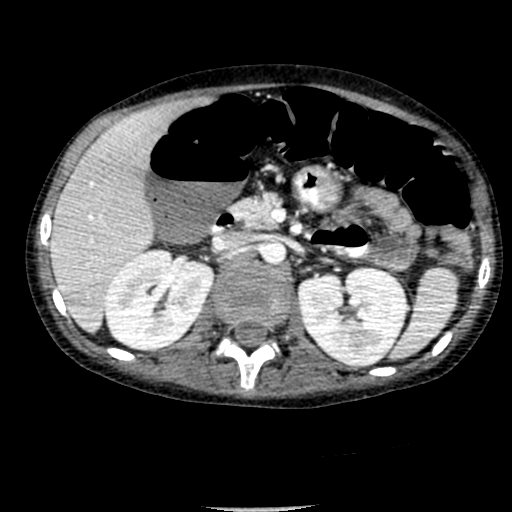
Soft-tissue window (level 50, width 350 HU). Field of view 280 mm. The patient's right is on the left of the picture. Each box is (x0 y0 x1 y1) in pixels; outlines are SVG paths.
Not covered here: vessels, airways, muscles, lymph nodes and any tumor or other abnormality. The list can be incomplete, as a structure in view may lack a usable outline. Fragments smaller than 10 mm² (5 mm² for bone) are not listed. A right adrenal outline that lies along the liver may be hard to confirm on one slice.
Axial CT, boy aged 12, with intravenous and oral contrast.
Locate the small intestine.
Outline M357 185H370L392 191L401 197L411 216L418 222L460 230L466 233L467 240L460 246L441 248L431 257L416 258L403 270L376 265L369 258L375 236L372 232L373 218L367 211L362 210L339 221L329 219L346 204Z.
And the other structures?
Spinal canal: (235 321 265 346)
Liver: outline M201 95H214L215 98L210 103L179 114L151 148L143 192L153 217V237L145 248L124 261L112 274L105 290L102 323L96 332L88 333L72 316L52 269L50 234L60 194L83 152L113 123L150 106Z
Spleen: outline M438 266L450 269L457 277V296L449 318L440 331L414 354L399 360L389 359L391 351L410 322L416 292L423 273L428 268Z
Stomach: (291 165 342 213)
Pancreas: outline M271 191L279 196L280 201L272 208L267 215L251 223L245 222L240 218V208L244 203L257 196Z
Duodenum: (215 212 234 232); (310 222 369 254)
Large intestine: outline M294 84L345 96L436 133L467 177L474 209V219L469 228L422 222L397 187L383 180L364 177L353 167L340 166L331 155L323 154L256 168L247 176L240 193L213 217L211 229L201 241L177 245L163 240L156 228L146 183L152 152L172 124L182 115L210 106L229 93Z; (440 248 474 272)
Right kidney: outline M150 250H164L180 264L201 262L212 270L214 278L197 316L177 340L156 349H137L110 332L106 318V294L116 272L129 260Z
Left kidney: outline M359 267L379 268L394 276L407 301L403 324L390 348L378 360L363 365L338 361L317 343L306 328L298 297L299 284L310 276L334 274L343 280Z
Bones: (40 214 50 244); (53 290 66 314); (108 348 133 360); outline M225 339L228 340L231 344H234L241 349L247 357H250L255 351L264 345H268L273 350V357L265 360L260 365L255 375L252 387L246 388L241 385V374L237 360L231 356L226 355L222 351L218 353L219 347L222 341Z; (370 367 394 375); (432 333 451 355); (478 259 489 287)
Skin surface: outline M272 63L337 68L383 82L430 108L468 142L493 190L503 248L499 294L482 333L467 354L436 379L366 399L305 409L181 401L127 387L82 367L60 349L46 330L32 300L26 276L28 224L38 193L56 157L90 118L149 86L199 70Z